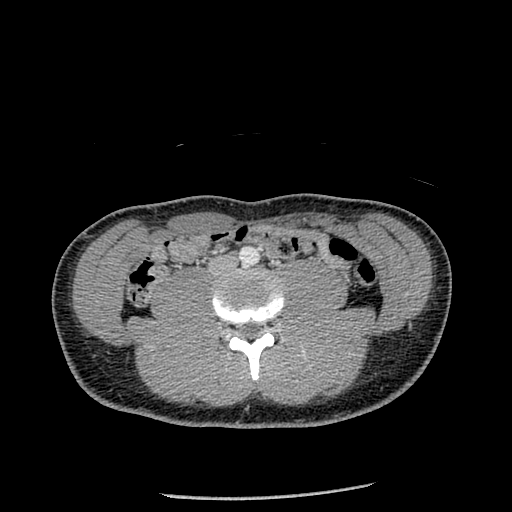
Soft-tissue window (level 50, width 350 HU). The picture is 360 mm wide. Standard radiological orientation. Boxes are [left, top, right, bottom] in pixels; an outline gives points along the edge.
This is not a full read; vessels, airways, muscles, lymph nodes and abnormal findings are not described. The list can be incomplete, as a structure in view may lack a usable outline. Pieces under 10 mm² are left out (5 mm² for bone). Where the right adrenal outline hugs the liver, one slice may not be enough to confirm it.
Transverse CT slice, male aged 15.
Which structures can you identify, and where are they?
Small intestine at outline 249,224 267,224 324,233 326,234 323,241 325,253 333,261 342,264 343,267 335,268 323,262 316,253 314,240 306,234 269,234 259,245 231,245 215,242 205,256 191,264 166,263 150,254 154,246 171,238; 16.1 cm². The large intestine is at [125, 257, 166, 307]; [265, 236, 314, 260]; outline 334,236 338,236 350,243 371,262 377,276 373,284 368,286 359,285 354,279 352,267 348,263 332,257 328,253 327,242 330,238; 17.7 cm². The bones are at outline 217,304 229,313 238,312 241,310 255,311 259,308 263,308 264,318 260,321 256,321 250,318 243,322 235,322 230,318 225,318 219,315 216,311; outline 267,333 273,337 273,343 271,345 266,346 261,351 259,357 258,377 254,379 250,373 250,366 247,356 239,349 232,349 230,347 230,340 236,337 244,340 249,344 252,344. The skin surface is at outline 302,193 375,200 403,208 422,219 441,241 451,270 449,310 433,356 407,390 377,409 326,425 239,429 177,425 120,411 95,400 79,385 66,362 56,332 52,285 63,253 83,230 100,218 129,206 202,195 254,201.